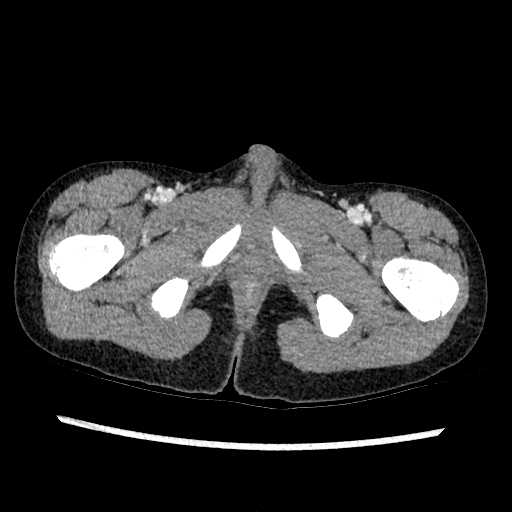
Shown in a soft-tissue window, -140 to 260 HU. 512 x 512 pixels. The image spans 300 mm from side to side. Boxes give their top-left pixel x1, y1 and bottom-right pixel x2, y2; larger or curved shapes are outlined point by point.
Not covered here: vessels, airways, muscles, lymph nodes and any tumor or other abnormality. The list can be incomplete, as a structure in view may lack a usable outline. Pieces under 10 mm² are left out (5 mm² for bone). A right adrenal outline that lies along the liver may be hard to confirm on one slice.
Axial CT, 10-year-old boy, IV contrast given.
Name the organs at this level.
Upper right femur, rectum and upper left femur.
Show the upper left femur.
Outline [393, 259, 428, 262, 443, 274, 449, 274, 453, 278, 457, 285, 457, 293, 451, 305, 442, 315, 429, 320, 421, 320, 393, 294, 382, 278, 384, 267]; area 11.1 cm².
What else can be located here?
Upper right femur: outline [76, 235, 112, 236, 119, 240, 122, 245, 121, 256, 113, 266, 99, 278, 79, 289, 64, 285, 58, 275, 52, 271, 49, 259, 51, 252, 60, 242]; area 10.0 cm²
Rectum: x1=240 y1=274 x2=259 y2=303; area 1.7 cm²
Remaining bones: x1=151 y1=277 x2=188 y2=318; outline [238, 224, 240, 226, 239, 237, 235, 245, 227, 255, 219, 263, 215, 265, 203, 266, 201, 262, 207, 249, 220, 236]; outline [275, 227, 282, 235, 289, 240, 295, 248, 300, 263, 299, 270, 297, 271, 290, 269, 280, 259, 276, 252, 272, 239, 272, 230]; x1=316 y1=294 x2=353 y2=337
Body surface (skin): outline [255, 146, 267, 146, 279, 152, 321, 182, 381, 182, 408, 186, 441, 198, 457, 211, 479, 246, 487, 282, 483, 326, 473, 346, 458, 362, 433, 377, 398, 389, 340, 401, 292, 404, 252, 399, 232, 390, 212, 394, 182, 393, 125, 381, 55, 357, 31, 340, 16, 311, 16, 253, 30, 210, 56, 180, 80, 166, 111, 160, 152, 162, 203, 172, 221, 166]